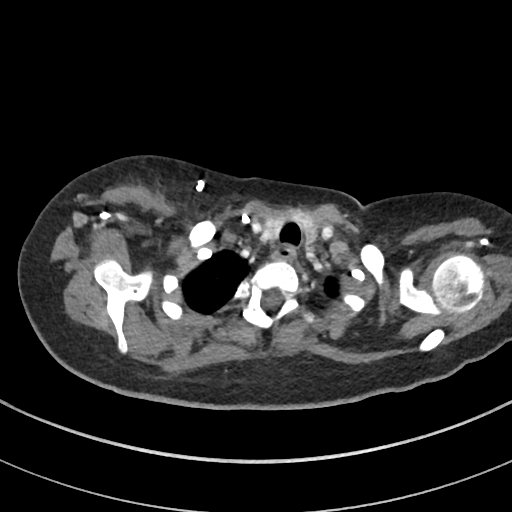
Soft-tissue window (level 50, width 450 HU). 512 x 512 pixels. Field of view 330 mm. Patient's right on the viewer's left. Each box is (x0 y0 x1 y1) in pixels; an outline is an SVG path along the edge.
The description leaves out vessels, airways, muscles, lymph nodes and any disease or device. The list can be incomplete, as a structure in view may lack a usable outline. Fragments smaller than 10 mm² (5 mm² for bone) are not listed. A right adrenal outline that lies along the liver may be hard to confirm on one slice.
CT, axial slice, 13-year-old male, contrast given.
Structures:
[{"structure": "vertebral canal", "location": ["(262 289 282 309)"]},
{"structure": "right lung", "location": ["outline M224 251L232 252L244 261L247 272L237 284L233 294L222 305L209 313L198 311L192 308L186 300L183 284L206 261Z"], "area": "area 10.7 cm²"},
{"structure": "left lung", "location": ["(324 277 338 297)"], "area": "area 1.1 cm²"},
{"structure": "esophagus", "location": ["(271 245 296 260)"], "area": "area 1.4 cm²"},
{"structure": "bone", "location": ["outline M107 260L116 262L121 269L130 276L145 273H149L151 276V281L145 296L140 300L129 299L124 303L121 330L127 346L125 351L119 347L118 334L107 312V292L96 280L94 274L96 267Z", "(162 301 181 319)", "(163 276 177 293)", "(189 221 215 247)", "(197 247 211 259)", "(235 282 249 297)", "outline M275 262H284L294 270L297 278V287L295 291L282 290L276 285L260 289L261 295L259 306L272 320L270 325L263 327L248 321L244 317L243 311L248 306L252 295V279L260 269L267 264Z", "(277 297 297 317)", "(344 295 364 311)", "(351 269 364 280)", "(361 245 383 283)", "outline M405 270H409L411 272L412 286L416 290L424 291L431 298L432 302L439 311L438 313L433 314L416 311L400 301V278L402 272Z", "outline M437 329L443 332V337L440 342L430 349H421L420 346L422 342L429 334Z", "(433 256 483 311)"]},
{"structure": "body surface (skin)", "location": ["outline M138 154L176 158L237 176L331 188L362 202L422 192H456L510 210V343L440 381L400 393L318 409L260 411L177 407L125 397L81 379L50 354L30 324L18 287L20 252L42 210L68 183L102 164Z"]}]